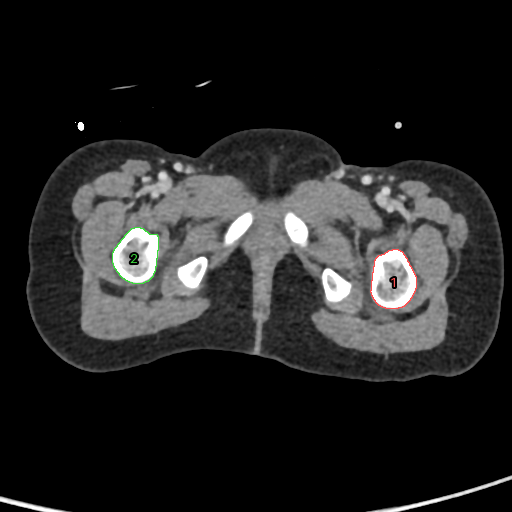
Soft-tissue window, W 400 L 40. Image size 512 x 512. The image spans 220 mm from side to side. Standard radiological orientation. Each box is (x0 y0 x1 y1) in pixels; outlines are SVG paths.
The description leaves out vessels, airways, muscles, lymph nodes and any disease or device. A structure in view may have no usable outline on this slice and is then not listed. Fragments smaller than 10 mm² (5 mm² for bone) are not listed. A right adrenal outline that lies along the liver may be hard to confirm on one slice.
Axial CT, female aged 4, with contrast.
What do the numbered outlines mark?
1: left proximal femur
2: right proximal femur
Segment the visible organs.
- Right proximal femur: (112 227 158 283)
- Left proximal femur: (370 249 416 308)
- Other bones: (178 257 207 288); (226 213 251 243); (285 213 307 244); (322 268 350 301)
- Skin surface: outline M256 128H285L311 134L334 148L347 164L373 167L404 160L439 162L464 172L483 189L495 211L501 232L505 284L495 334L477 362L453 375L403 381H364L309 373L244 353L197 350L126 369L90 371L65 361L46 344L34 324L28 305V238L36 204L56 167L79 148L102 140H139L194 157L231 134Z